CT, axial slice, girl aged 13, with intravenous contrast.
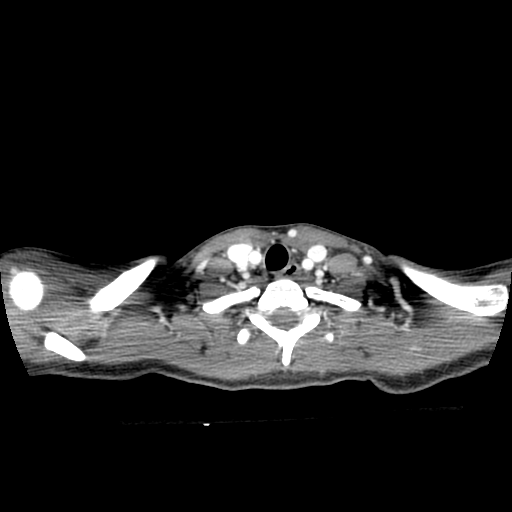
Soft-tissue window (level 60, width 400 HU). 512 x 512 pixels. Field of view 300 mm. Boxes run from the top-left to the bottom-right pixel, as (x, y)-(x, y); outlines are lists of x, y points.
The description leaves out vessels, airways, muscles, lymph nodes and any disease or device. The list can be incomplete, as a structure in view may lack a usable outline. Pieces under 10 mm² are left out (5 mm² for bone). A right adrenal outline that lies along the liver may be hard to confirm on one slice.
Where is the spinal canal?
Outline (281, 307) (289, 308) (296, 313) (298, 321) (292, 328) (278, 328) (273, 325) (270, 315) (272, 312).
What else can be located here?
Esophagus: (282, 262)-(298, 277)
Skeleton: outline (13, 271) (32, 272) (39, 279) (42, 285) (42, 295) (39, 302) (32, 309) (24, 310) (14, 303) (9, 293) (10, 282) (16, 274); outline (49, 332) (54, 332) (72, 343) (82, 352) (85, 357) (81, 360) (74, 360) (47, 349) (44, 345) (44, 342) (46, 334); outline (148, 261) (154, 261) (149, 273) (122, 302) (110, 310) (96, 313) (90, 310) (91, 308) (89, 301) (102, 288) (111, 283) (124, 272) (138, 267); outline (253, 286) (259, 290) (259, 293) (248, 300) (234, 303) (216, 314) (209, 314) (203, 309) (203, 305) (207, 302) (213, 301) (230, 293) (246, 290); (237, 328)-(249, 344); outline (281, 279) (288, 279) (299, 286) (303, 297) (307, 301) (308, 313) (312, 311) (320, 313) (320, 320) (316, 326) (298, 338) (292, 349) (289, 363) (286, 366) (282, 362) (283, 349) (273, 338) (256, 327) (246, 313) (247, 310) (251, 314) (257, 313) (259, 311) (258, 301) (267, 286) with a hole (280, 306) (287, 306) (298, 314) (303, 311) (301, 323) (287, 331) (271, 326) (261, 313) (263, 311) (270, 313); outline (309, 286) (346, 296) (356, 300) (360, 305) (356, 310) (348, 311) (334, 303) (309, 297) (305, 289); (325, 333)-(333, 341); outline (405, 267) (424, 274) (431, 274) (461, 286) (504, 286) (506, 289) (504, 307) (492, 315) (482, 316) (455, 308) (440, 301) (415, 283) (405, 272)
Outer skin contour: outline (296, 222) (316, 224) (366, 242) (390, 256) (420, 260) (435, 268) (470, 268) (510, 259) (510, 311) (486, 364) (467, 375) (404, 395) (385, 393) (369, 383) (354, 380) (300, 389) (227, 391) (156, 374) (127, 381) (102, 381) (32, 375) (27, 370) (6, 312) (0, 272) (1, 253) (21, 246) (38, 246) (95, 262) (125, 262) (145, 256) (174, 259) (233, 226)